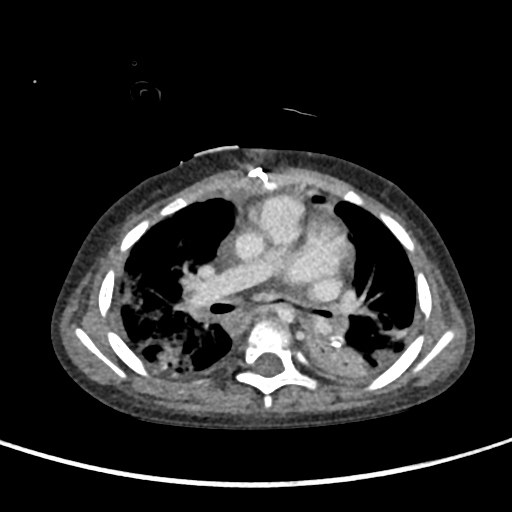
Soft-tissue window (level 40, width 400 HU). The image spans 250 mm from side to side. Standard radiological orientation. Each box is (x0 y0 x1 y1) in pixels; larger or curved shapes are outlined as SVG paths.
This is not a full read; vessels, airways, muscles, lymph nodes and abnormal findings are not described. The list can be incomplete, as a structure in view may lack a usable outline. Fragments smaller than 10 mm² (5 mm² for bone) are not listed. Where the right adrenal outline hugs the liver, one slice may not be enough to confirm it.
Pediatric CT, axial slice, male aged 2, with contrast.
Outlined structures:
| Structure | Location |
|---|---|
| Spinal canal | (258 353 281 376) |
| Right lung | outline M214 198L233 205V226L211 260L180 278L181 293L173 305V310L183 317L186 330L199 333L216 324L231 340V347L224 356L198 370L184 351L182 339L175 334L141 341L130 339L122 319V308L130 302V294L122 288V278L130 250L152 226L190 204Z |
| Left lung | outline M340 202L358 206L380 221L400 244L413 273L415 303L410 323L386 330L384 342L370 350L359 349L346 338L351 318L369 312V300L366 292L357 291L352 283L356 250L348 227L334 211Z |
| Heart | outline M277 195H292L308 204L325 208L345 226L346 237L353 246L354 262L347 287L338 298L325 303L315 302L279 274L257 282L246 273L236 250V235L251 205Z |
| Esophagus | (234 319 249 334) |
| Skeleton | outline M78 329L81 330L89 338L103 356L123 373V376L119 375L82 342L76 333V330Z; (99 271 113 315); outline M110 332L115 334L140 361L145 374L135 371L124 362L114 351L108 339V334Z; (121 222 147 250); (161 198 185 214); outline M262 323H265L278 333H282L286 341L281 348L289 351L293 367L300 375L314 382L313 387L298 383H285L277 387L269 393L270 403L268 406L265 404V394L259 388L240 381L237 378L238 375L244 373L257 374L265 378H270L280 374L285 369L281 358L272 351L262 352L251 363L246 361V353L252 332L257 325Z; (344 192 361 203); outline M421 336L423 338L421 347L411 363L395 379L381 387L371 389L370 386L373 382L394 364L409 346Z; outline M382 214L395 221L404 230L413 245L412 249H409L401 242L382 219Z; outline M447 332H450L452 336L446 344L422 367L415 370Z; (417 274 431 316) |
| Outer skin contour | outline M245 146L305 150L347 160L392 182L425 213L449 251L473 316L474 339L469 361L463 372L442 393L406 411L351 423L293 429H206L153 423L115 411L85 391L66 372L52 344V314L66 275L98 219L119 198L151 176L192 156Z |